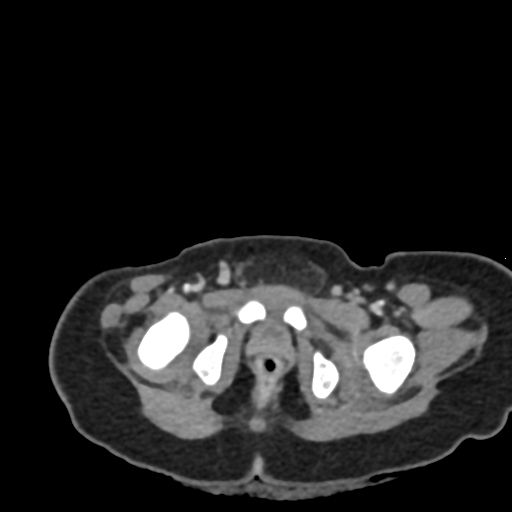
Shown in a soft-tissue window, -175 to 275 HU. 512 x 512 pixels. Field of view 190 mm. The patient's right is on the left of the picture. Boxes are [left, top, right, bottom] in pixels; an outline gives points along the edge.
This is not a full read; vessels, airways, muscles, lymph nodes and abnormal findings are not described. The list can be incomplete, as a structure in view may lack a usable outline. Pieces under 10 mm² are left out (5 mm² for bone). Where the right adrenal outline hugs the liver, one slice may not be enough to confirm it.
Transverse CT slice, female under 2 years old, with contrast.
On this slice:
[{"structure": "urinary bladder", "location": ["[251, 320, 290, 341]"]},
{"structure": "rectum", "location": ["[252, 352, 284, 403]"]},
{"structure": "right proximal femur", "location": ["[138, 312, 189, 369]"]},
{"structure": "left proximal femur", "location": ["[363, 335, 414, 393]"]},
{"structure": "other bones", "location": ["outline 220,335 225,336 227,340 226,347 221,359 220,375 213,384 207,384 193,368 193,363 198,355 206,347 211,345", "[238, 301, 265, 323]", "[284, 306, 306, 330]", "[312, 352, 338, 398]"]},
{"structure": "skin surface", "location": ["outline 256,234 323,240 366,262 404,250 461,250 510,264 511,407 504,427 480,439 466,439 434,463 382,469 365,479 328,486 272,485 261,479 232,487 190,485 162,473 130,465 85,437 66,412 48,369 52,333 72,295 89,279 107,270 156,262 216,238"]}]